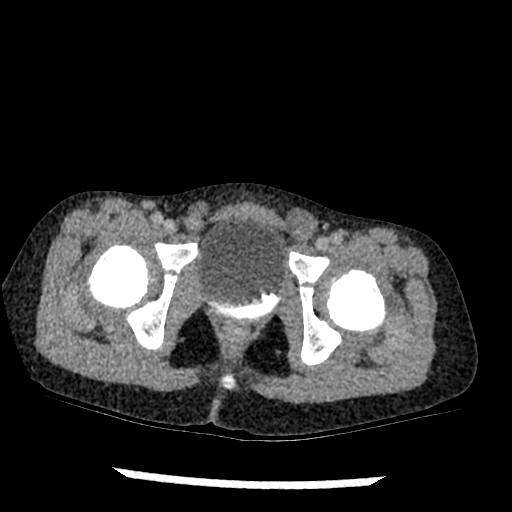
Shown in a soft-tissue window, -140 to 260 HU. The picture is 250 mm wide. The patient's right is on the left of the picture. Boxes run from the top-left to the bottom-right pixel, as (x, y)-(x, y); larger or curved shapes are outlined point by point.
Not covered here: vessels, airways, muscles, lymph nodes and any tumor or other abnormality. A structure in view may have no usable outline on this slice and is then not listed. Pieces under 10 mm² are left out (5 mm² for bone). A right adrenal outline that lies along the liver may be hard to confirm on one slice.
Pediatric CT, axial slice, male, 4 years old, with intravenous contrast.
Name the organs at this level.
Urinary bladder, rectum, gonads (testes), right proximal femur and left proximal femur.
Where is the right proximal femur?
Outline (117, 245) (129, 246) (143, 254) (149, 264) (151, 274) (144, 295) (133, 305) (123, 308) (109, 307) (99, 303) (91, 295) (88, 286) (90, 272) (98, 258) (106, 250).
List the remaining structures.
- Urinary bladder: outline (229, 220) (268, 226) (278, 232) (285, 243) (285, 284) (276, 306) (263, 315) (235, 317) (213, 307) (202, 291) (199, 272) (202, 242) (212, 227)
- Rectum: outline (226, 319) (241, 319) (249, 322) (249, 336) (247, 340) (240, 352) (236, 356) (230, 358) (227, 357) (225, 353) (221, 337) (222, 322)
- Gonads (testes): (188, 200)-(209, 222); outline (294, 208) (301, 208) (306, 210) (311, 213) (317, 221) (317, 230) (313, 236) (307, 241) (301, 241) (297, 239) (293, 235) (287, 223) (286, 214) (288, 211)
- Left proximal femur: outline (352, 269) (371, 274) (383, 298) (385, 307) (383, 322) (370, 330) (355, 331) (342, 327) (334, 322) (328, 311) (327, 300) (332, 285)
- Other bones: outline (166, 274) (177, 276) (177, 279) (167, 307) (163, 341) (159, 347) (149, 349) (144, 347) (137, 340) (127, 317) (132, 311) (144, 306) (148, 302) (155, 301) (160, 297) (164, 288) (164, 276); outline (191, 242) (197, 245) (197, 254) (191, 261) (184, 265) (179, 272) (177, 272) (174, 269) (167, 270) (162, 266) (155, 248) (155, 245) (157, 243) (185, 244); (224, 376)-(232, 387); outline (292, 251) (313, 257) (325, 257) (328, 259) (329, 263) (314, 282) (304, 281) (300, 283) (297, 276) (290, 269) (289, 266) (289, 255); outline (300, 286) (310, 287) (313, 289) (312, 309) (314, 315) (335, 330) (341, 338) (341, 341) (323, 361) (313, 365) (308, 365) (303, 362) (300, 355) (303, 343) (304, 327) (302, 301) (299, 289)
- Skin surface: outline (227, 183) (271, 186) (341, 212) (406, 226) (435, 242) (457, 278) (475, 337) (475, 372) (466, 388) (441, 404) (415, 413) (320, 433) (271, 437) (215, 427) (145, 421) (64, 397) (42, 386) (22, 358) (1, 299) (1, 282) (42, 217) (61, 201) (82, 192) (106, 190) (160, 195)